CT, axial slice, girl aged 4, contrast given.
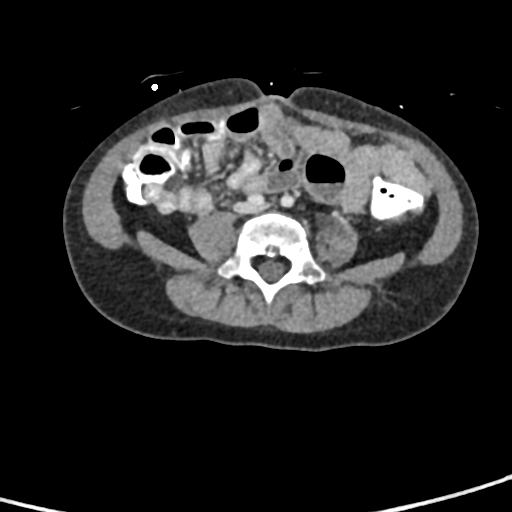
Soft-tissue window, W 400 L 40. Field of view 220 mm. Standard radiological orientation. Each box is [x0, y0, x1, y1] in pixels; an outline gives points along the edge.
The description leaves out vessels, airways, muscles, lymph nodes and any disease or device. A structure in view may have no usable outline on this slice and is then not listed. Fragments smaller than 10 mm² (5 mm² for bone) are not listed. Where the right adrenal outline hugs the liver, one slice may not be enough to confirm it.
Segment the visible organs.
- Small bowel: outline 266,102 277,104 299,122 341,130 357,145 387,143 408,149 432,181 429,194 426,196 375,173 371,176 368,210 365,213 348,213 337,205 312,197 302,186 271,193 246,193 224,187 227,178 244,160 243,148 263,160 259,174 272,172 278,166 278,155 258,132 241,142 226,137 219,169 211,175 207,173 201,155 202,143 207,139 193,135 184,140 183,145 191,149 191,170 173,173 163,188 172,193 178,193 180,185 209,190 216,206 212,211 202,216 183,210 162,214 154,204 139,206 128,200 121,179 122,170 154,130 167,124 219,117; area 34.2 cm²
- Large bowel: [370, 175, 425, 225]; area 3.7 cm²
- Bone: outline 267,214 285,216 300,225 305,233 309,253 321,272 322,280 315,284 305,279 288,283 278,289 269,302 254,281 238,273 226,278 219,272 220,267 229,260 239,264 240,258 236,254 244,225 250,220 with a hole 269,243 278,245 280,252 292,262 291,269 272,285 267,284 249,265 249,258 264,253 264,248
- Body surface (skin): outline 224,78 245,80 266,94 284,97 308,86 342,92 404,118 424,132 453,161 473,196 479,228 475,255 463,288 438,321 424,331 395,343 294,351 148,337 117,325 86,298 70,265 62,227 66,194 78,168 109,134 155,102 184,88